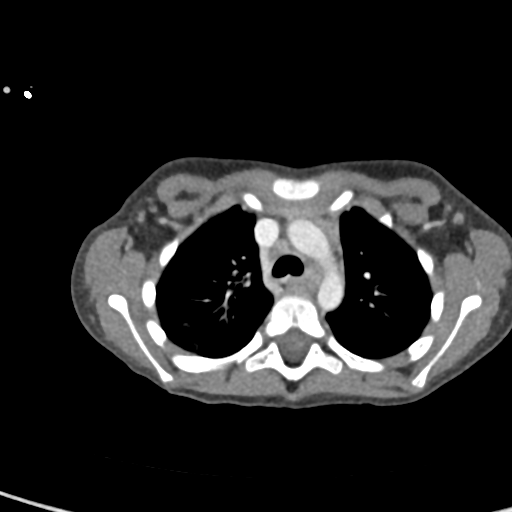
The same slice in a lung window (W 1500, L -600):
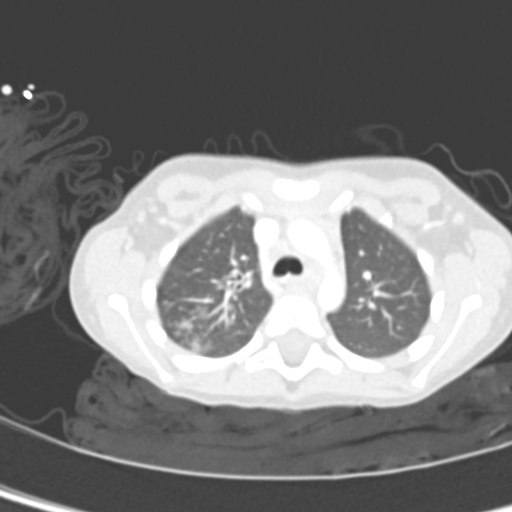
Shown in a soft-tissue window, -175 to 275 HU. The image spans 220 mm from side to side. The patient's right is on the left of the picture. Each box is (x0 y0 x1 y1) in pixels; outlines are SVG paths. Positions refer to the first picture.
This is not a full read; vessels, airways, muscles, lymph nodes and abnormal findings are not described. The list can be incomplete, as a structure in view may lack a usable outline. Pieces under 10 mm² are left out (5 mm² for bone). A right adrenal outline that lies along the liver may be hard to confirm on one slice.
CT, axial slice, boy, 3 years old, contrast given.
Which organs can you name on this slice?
Right lung, spinal canal, esophagus, thymus and left lung.
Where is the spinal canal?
At (279 331 309 361).
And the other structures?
Right lung: outline M235 206L254 218L253 240L257 246L259 274L272 300L251 338L242 347L228 355L210 357L200 352L197 343L187 349L168 336L158 312L156 289L180 246L209 221Z with a hole M235 267L242 273L251 271L252 284L243 289L240 285L236 287V297L229 300V321L226 323L218 320L223 309L214 310L223 300L225 281Z
Esophagus: (288 266 321 290)
Thymus: (313 216 334 239)
Left lung: outline M353 208L361 209L411 249L431 293L429 316L417 337L406 347L383 357H365L345 347L336 338L327 319L346 296L340 219Z
Bones: outline M113 294L120 295L125 299L129 318L135 330L149 354L158 365L172 377L170 380L164 381L161 378L156 367L146 355L135 338L126 319L118 310L108 303V298Z; (142 281 155 307); (147 321 165 345); (160 240 177 265); outline M257 332L261 336V344L240 362L233 360L224 363L220 367L215 369H210L201 372H190L181 369L175 364L173 360V358L177 355L199 356L209 359L227 358L244 348L253 339Z; (244 194 260 207); outline M271 343L276 345L283 364L288 368H298L306 358L311 346L313 344H317L326 356L332 357L341 363V369L337 373H333L317 365L297 379H289L273 367H263L248 371L246 369V361L265 350Z; (266 297 324 337); (273 180 318 199); outline M331 337L340 346L350 353L360 358L376 362L380 364L382 368L378 371H363L350 367L328 344V341Z; (330 191 351 210); (381 216 390 224); (409 336 432 360); outline M471 295H478L481 299V303L476 308L470 310L464 316L448 346L430 366L423 385L420 387L414 385L412 383L413 380L438 354L450 336L460 315L462 302Z; (418 250 432 273); (431 292 443 320)
Skin surface: outline M194 156L255 159L291 165L391 158L410 160L432 168L510 229V336L431 393L396 405H330L295 409L254 407L197 401L161 388L128 367L89 333L74 306L71 277L78 251L94 228L156 169L172 160Z